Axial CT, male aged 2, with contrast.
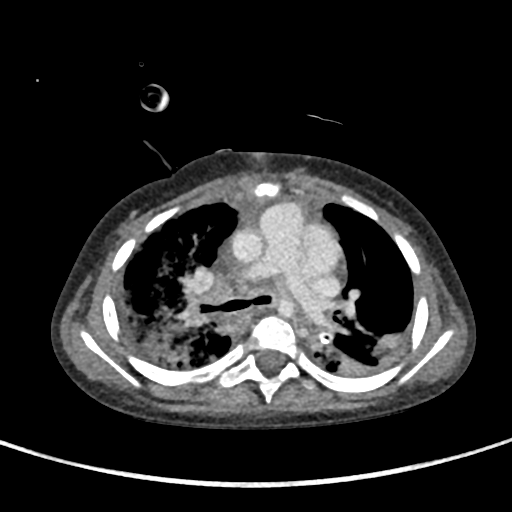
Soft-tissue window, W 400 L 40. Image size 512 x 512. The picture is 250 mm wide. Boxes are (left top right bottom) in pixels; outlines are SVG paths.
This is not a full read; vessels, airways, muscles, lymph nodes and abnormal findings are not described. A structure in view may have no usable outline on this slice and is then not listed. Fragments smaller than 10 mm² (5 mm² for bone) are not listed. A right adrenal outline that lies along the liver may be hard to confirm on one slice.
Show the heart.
Outline M284 201L297 204L323 220L340 248L341 257L335 268L340 289L333 302L318 314H309L302 309L282 285L245 275L232 252V242L238 234L253 224L266 208Z.
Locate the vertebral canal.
At (258 351 283 375).
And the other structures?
Right lung: outline M219 202L236 212L235 228L220 245L210 265L187 268L178 277L179 300L171 307L162 306L155 313V319L146 325L144 316L133 307L124 286L128 263L144 241L168 220L199 206Z; (189 331 230 365)
Esophagus: (234 314 251 334)
Thymus: (240 198 264 221)
Left lung: outline M328 204L349 208L377 224L401 253L411 277L413 297L409 321L399 331L379 335L369 346L366 361L346 353L335 343L338 336L352 333L350 322L356 328L360 326L356 302L361 292L356 287L346 288V255L337 230L323 214Z
Bone: outline M82 332L87 333L97 346L116 365L132 377L138 384L135 385L132 383L109 362L90 349L86 345L81 335Z; (103 296 118 339); (112 239 134 270); outline M239 345L242 347L241 355L210 379L204 381L190 380L176 385H164L150 379L138 371L129 360L130 357H132L162 369L178 372H190L212 364Z; outline M175 208L176 210L169 217L153 229L149 231L146 230V226L155 217Z; outline M250 355L253 356L255 366L263 377L269 381L273 380L279 382L277 388L270 395L271 396L269 401L266 400V396L260 388L262 382L259 380L246 378L238 383L229 386H224L220 382V379L225 372H228L232 368L238 366Z; (253 316 295 357); (255 184 275 195); (278 363 298 381); outline M302 353L311 363L321 370L334 376L343 378H365L380 374L398 366L399 369L389 380L378 387L360 392H344L328 387L306 370L299 363L300 354Z; outline M344 196L370 208L375 213L377 218L374 219L348 204L342 198Z; (395 235 419 272); outline M448 331H450L451 334L444 345L420 366L413 374L403 381H401V379L425 357L439 338Z; (412 298 428 348)
Body surface (skin): outline M222 150L308 154L348 164L392 186L427 219L455 267L475 323V345L469 363L448 389L412 409L351 423L291 429H206L152 423L123 415L93 399L68 376L52 344V316L64 283L94 227L131 192L149 182L167 179L177 168Z